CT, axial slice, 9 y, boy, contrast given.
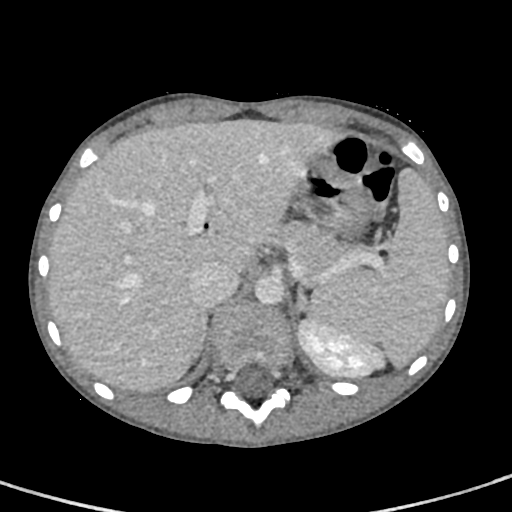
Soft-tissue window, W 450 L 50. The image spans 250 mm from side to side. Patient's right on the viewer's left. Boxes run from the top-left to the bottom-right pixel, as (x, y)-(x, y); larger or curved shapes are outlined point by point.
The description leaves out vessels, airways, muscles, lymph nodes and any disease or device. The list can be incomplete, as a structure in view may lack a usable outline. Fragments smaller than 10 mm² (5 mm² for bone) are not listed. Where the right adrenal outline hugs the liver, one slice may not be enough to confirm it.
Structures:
| Label | Position |
|---|---|
| Liver | outline (226, 120) (320, 126) (338, 132) (341, 137) (308, 160) (284, 212) (257, 248) (250, 269) (239, 272) (230, 264) (207, 261) (189, 272) (187, 292) (199, 310) (200, 332) (189, 365) (175, 383) (156, 391) (138, 391) (90, 375) (64, 347) (48, 295) (52, 242) (75, 184) (103, 154) (132, 136) (161, 128) |
| Right adrenal | outline (203, 314) (206, 315) (207, 319) (207, 334) (199, 357) (196, 362) (192, 364) (192, 361) (202, 336) |
| Vertebral canal | (236, 364)-(271, 398) |
| Pancreas | outline (293, 221) (312, 224) (335, 240) (349, 244) (352, 247) (325, 269) (308, 277) (302, 272) (296, 262) (292, 249) (279, 239) (281, 228) (288, 222) |
| Stomach | outline (317, 158) (331, 159) (339, 170) (352, 177) (364, 197) (366, 213) (361, 221) (352, 227) (340, 230) (316, 224) (291, 206) (293, 194) (306, 166) |
| Left adrenal | (294, 283)-(308, 316) |
| Left kidney | outline (306, 319) (318, 322) (375, 347) (383, 356) (383, 365) (375, 367) (367, 375) (359, 377) (342, 377) (325, 373) (316, 366) (300, 345) (298, 333) (300, 325) |
| Spleen | outline (405, 168) (415, 170) (424, 178) (441, 214) (450, 284) (437, 331) (418, 355) (406, 365) (398, 366) (389, 360) (379, 343) (366, 341) (310, 317) (308, 311) (314, 289) (345, 270) (365, 267) (382, 275) (388, 273) (388, 254) (400, 222) (398, 180) |
| Large bowel | outline (346, 134) (381, 146) (390, 151) (396, 159) (393, 185) (383, 219) (381, 221) (369, 219) (367, 230) (356, 237) (346, 232) (368, 218) (369, 208) (366, 196) (352, 174) (341, 169) (332, 157) (319, 156) (339, 142) |
| Bone | (38, 256)-(48, 276); (48, 322)-(60, 345); (49, 204)-(61, 221); (80, 148)-(97, 167); (94, 383)-(113, 399); (167, 387)-(191, 403); outline (282, 388) (286, 390) (289, 394) (289, 399) (285, 401) (282, 407) (274, 407) (266, 417) (258, 424) (251, 418) (246, 417) (239, 410) (235, 408) (226, 408) (221, 402) (222, 396) (226, 392) (230, 391) (233, 392) (240, 400) (245, 402) (254, 411) (256, 411) (261, 407) (265, 401) (272, 396) (272, 394) (274, 394) (277, 390); (332, 382)-(357, 394); (402, 142)-(423, 163); (409, 356)-(426, 374); (438, 192)-(448, 211); (445, 299)-(455, 321); (448, 244)-(458, 262) |
| Body surface (skin) | outline (179, 92) (240, 101) (292, 95) (348, 100) (387, 112) (409, 126) (427, 145) (459, 206) (469, 258) (469, 290) (463, 320) (453, 345) (433, 374) (409, 396) (383, 413) (336, 433) (265, 447) (233, 447) (172, 439) (126, 423) (90, 402) (58, 371) (36, 329) (28, 290) (30, 252) (42, 206) (72, 154) (96, 128) (139, 102) |